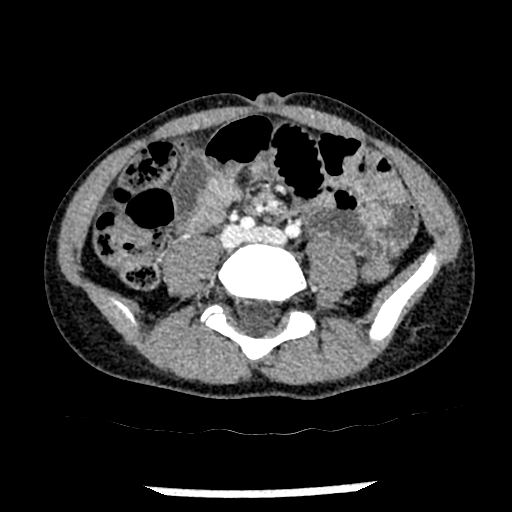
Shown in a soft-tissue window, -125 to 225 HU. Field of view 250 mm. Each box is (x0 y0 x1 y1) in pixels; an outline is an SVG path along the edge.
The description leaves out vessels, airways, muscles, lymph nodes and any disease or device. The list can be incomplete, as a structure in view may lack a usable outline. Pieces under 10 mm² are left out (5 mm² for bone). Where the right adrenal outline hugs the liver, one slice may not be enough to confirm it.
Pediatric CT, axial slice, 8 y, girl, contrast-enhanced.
Structures:
- Small bowel: outline M251 114L346 134L388 157L407 187L418 213L417 229L407 249L398 256L367 258L340 237L313 236L294 204L288 185L266 180L250 182L252 174L249 172L237 173L233 178L244 197L229 207L225 223L216 234L186 232L171 239L177 219L171 185L177 171L220 127Z
- Large bowel: outline M166 138L188 140L190 150L170 180L174 221L161 254L160 281L153 289L142 290L126 283L100 259L94 246L93 220L96 212L115 198L110 192L112 185L128 161L145 145Z; (265 207 294 224); (359 259 395 282)
- Bone: outline M115 301L121 303L128 309L132 315L133 321L114 302Z; outline M214 305L222 309L221 312L226 318V323L234 331L243 336L255 339L273 338L279 335L287 327L290 314L295 311L306 313L313 320L314 327L305 335L284 340L261 357L251 359L244 353L237 342L211 328L201 319L205 310Z; outline M250 244H265L288 252L296 261L305 286L282 300L243 297L231 293L221 281L218 273L233 254Z; outline M430 253L435 256L436 262L431 275L408 298L388 334L381 339H374L371 337L370 331L381 306L415 273Z
- Body surface (skin): outline M297 92L328 96L363 113L411 149L453 193L467 222L475 265L471 305L455 338L435 358L406 375L317 399L202 397L119 379L83 360L60 333L50 311L44 282V256L50 225L75 180L117 140L182 102L212 94L254 96Z